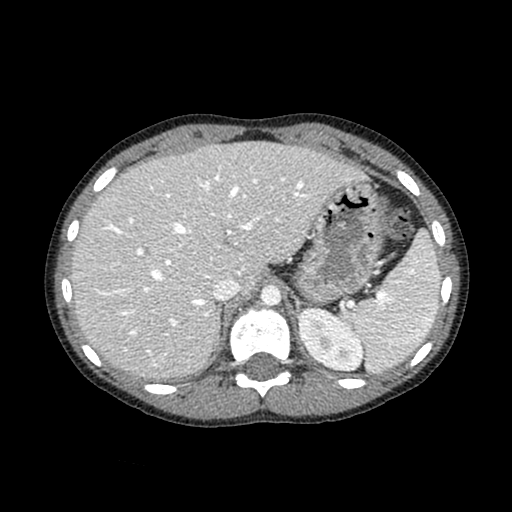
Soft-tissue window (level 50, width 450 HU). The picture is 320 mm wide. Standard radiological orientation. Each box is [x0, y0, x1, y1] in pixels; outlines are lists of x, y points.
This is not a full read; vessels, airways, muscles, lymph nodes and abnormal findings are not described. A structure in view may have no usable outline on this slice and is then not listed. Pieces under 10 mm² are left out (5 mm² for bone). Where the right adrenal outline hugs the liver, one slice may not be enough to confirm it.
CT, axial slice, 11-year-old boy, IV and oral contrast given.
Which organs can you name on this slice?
Liver, spinal canal, stomach, left adrenal gland, left kidney, spleen and large intestine.
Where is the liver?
Outline 245,141 281,143 314,150 354,166 371,180 353,181 335,188 311,220 294,254 281,263 264,265 243,289 215,303 220,319 219,334 211,356 200,369 178,378 151,378 130,375 113,367 84,335 76,304 74,251 87,214 115,181 142,164 203,146.
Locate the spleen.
Outline 422,228 430,236 439,272 439,295 433,322 423,341 406,359 388,369 368,372 365,369 365,346 344,315 384,282 405,257.
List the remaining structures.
- Spinal canal: [247, 354, 278, 379]
- Stomach: outline 355,184 370,186 379,196 383,215 379,256 360,289 344,293 327,303 313,303 297,292 293,276 299,264 310,254 316,220 327,201 341,189
- Left adrenal gland: outline 293,295 295,295 300,301 311,305 302,303 300,305 299,312 296,308 296,302 293,298
- Left kidney: outline 314,308 333,314 357,338 362,348 362,355 361,361 356,368 340,370 329,367 316,360 309,352 300,333 299,318 304,310
- Large intestine: [385, 206, 415, 241]
- Bones: [61, 279, 72, 301]; [67, 220, 78, 240]; [82, 345, 100, 365]; outline 111,168 115,169 113,177 99,191 95,191 93,186 96,180 105,171; [145, 384, 176, 394]; outline 251,309 256,311 262,309 272,310 285,320 289,333 287,357 292,358 292,362 284,363 269,352 257,351 238,365 233,366 230,364 236,360 230,344 232,328 236,321; outline 283,372 287,372 289,374 288,381 282,385 271,386 262,396 253,387 246,388 237,384 236,376 238,374 243,374 248,379 261,382 275,378; [338, 378, 364, 388]; outline 398,171 404,172 415,182 419,190 418,195 411,192 400,181 397,175; [410, 343, 431, 365]; [432, 221, 445, 245]; [441, 277, 451, 302]
- Skin surface: outline 305,112 343,118 385,136 424,170 451,207 465,244 469,286 459,329 441,362 405,393 358,415 319,423 250,423 228,427 181,425 144,413 92,383 62,346 50,320 44,292 44,271 52,232 66,200 79,181 118,142 169,118 187,114 269,118